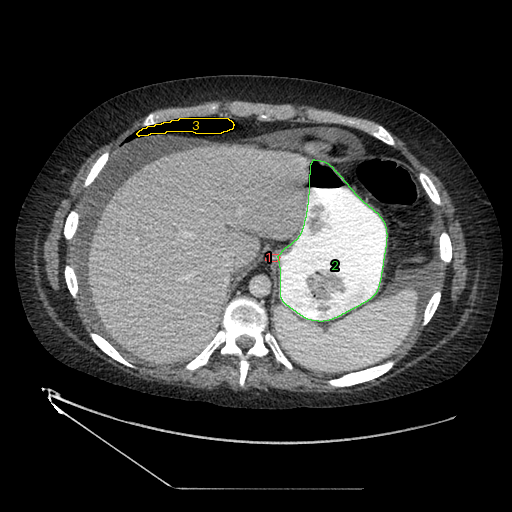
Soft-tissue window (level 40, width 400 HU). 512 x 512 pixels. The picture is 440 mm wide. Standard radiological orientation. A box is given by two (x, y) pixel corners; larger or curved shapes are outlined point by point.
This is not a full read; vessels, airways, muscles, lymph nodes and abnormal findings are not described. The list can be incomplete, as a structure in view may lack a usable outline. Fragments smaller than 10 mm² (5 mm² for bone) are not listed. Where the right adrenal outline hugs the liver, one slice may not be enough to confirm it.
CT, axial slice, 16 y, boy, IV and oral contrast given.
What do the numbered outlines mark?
1: esophagus
2: stomach
3: right lung
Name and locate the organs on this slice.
[{"structure": "liver", "location": ["outline (199, 146) (261, 148) (304, 156) (307, 169) (303, 215) (291, 237) (275, 239) (262, 236) (255, 257) (233, 272) (215, 331) (206, 345) (185, 359) (155, 363) (125, 349) (100, 319) (88, 283) (90, 243) (103, 209) (134, 173) (158, 158)"]},
{"structure": "right lung", "location": ["(136, 118)-(234, 136)"]},
{"structure": "spinal canal", "location": ["(237, 334)-(252, 348)"]},
{"structure": "esophagus", "location": ["(265, 253)-(280, 261)"]},
{"structure": "spleen", "location": ["outline (407, 287) (412, 287) (417, 294) (415, 316) (408, 334) (390, 354) (363, 367) (339, 372) (305, 368) (290, 358) (276, 335) (273, 322) (276, 304) (281, 304) (299, 319) (324, 329) (367, 304)"]},
{"structure": "stomach", "location": ["outline (313, 159) (332, 166) (379, 214) (387, 233) (376, 293) (345, 313) (323, 321) (307, 319) (282, 301) (277, 257) (302, 230)"]},
{"structure": "heart", "location": ["(299, 140)-(334, 154)"]},
{"structure": "large intestine", "location": ["outline (373, 157) (396, 159) (412, 173) (422, 192) (422, 198) (415, 207) (405, 210) (391, 209) (378, 203) (360, 185) (354, 174) (354, 167) (361, 160)"]},
{"structure": "skeleton", "location": ["(64, 212)-(78, 238)", "(65, 266)-(78, 296)", "outline (105, 153) (108, 155) (108, 158) (103, 167) (93, 180) (89, 184) (85, 185) (86, 178) (91, 168) (96, 161)", "outline (92, 334) (97, 334) (101, 336) (132, 366) (126, 365) (108, 355) (95, 343) (92, 339)", "(144, 114)-(154, 125)", "outline (244, 298) (255, 301) (263, 309) (266, 319) (264, 321) (265, 325) (260, 333) (263, 338) (263, 344) (268, 351) (261, 356) (248, 354) (248, 351) (255, 343) (255, 339) (241, 335) (235, 340) (235, 344) (241, 350) (241, 354) (248, 364) (243, 384) (239, 382) (239, 369) (242, 358) (238, 354) (223, 354) (221, 349) (226, 344) (224, 341) (212, 351) (203, 365) (193, 370) (188, 369) (186, 367) (187, 365) (203, 351) (215, 335) (218, 332) (224, 333) (227, 330) (224, 326) (225, 309) (233, 300) with a hole (239, 305) (251, 306) (255, 309) (257, 317) (253, 323) (240, 327) (229, 318) (230, 312)", "outline (268, 333) (273, 337) (285, 358) (291, 364) (290, 369) (276, 358) (270, 344) (265, 338) (266, 334)", "outline (388, 362) (392, 363) (391, 367) (387, 371) (373, 379) (347, 386) (333, 386) (330, 383) (331, 380) (341, 378) (349, 373) (358, 372)", "outline (378, 126) (381, 126) (390, 135) (393, 140) (392, 144) (385, 142) (373, 134) (373, 131) (377, 131) (375, 127)", "outline (422, 173) (429, 178) (435, 187) (440, 198) (439, 203) (436, 203) (431, 199) (422, 185) (420, 180) (420, 174)", "outline (436, 292) (439, 292) (440, 294) (439, 302) (430, 319) (424, 324) (424, 312) (426, 306) (431, 297)", "(439, 233)-(452, 262)"]},
{"structure": "outer skin contour", "location": ["outline (223, 74) (300, 78) (380, 96) (429, 120) (458, 150) (491, 203) (501, 236) (503, 259) (495, 312) (485, 340) (455, 375) (410, 395) (365, 405) (272, 411) (232, 409) (205, 401) (151, 395) (106, 383) (65, 365) (38, 340) (28, 322) (18, 290) (14, 239) (24, 200) (49, 156) (79, 120) (119, 94) (159, 82)"]}]